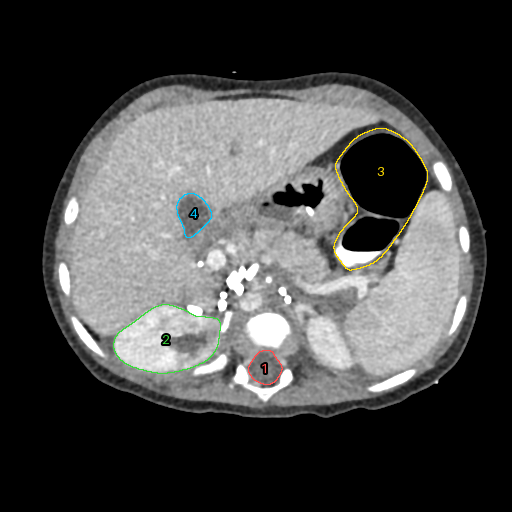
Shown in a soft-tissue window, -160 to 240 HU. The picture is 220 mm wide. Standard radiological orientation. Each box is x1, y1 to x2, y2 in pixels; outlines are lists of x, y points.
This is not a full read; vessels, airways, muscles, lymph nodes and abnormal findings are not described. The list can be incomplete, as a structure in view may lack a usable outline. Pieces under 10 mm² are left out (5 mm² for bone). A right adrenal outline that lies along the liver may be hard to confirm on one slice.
Pediatric CT, axial slice, male, 3 years old, contrast given.
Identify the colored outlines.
1: vertebral canal
2: right kidney
3: large bowel
4: gallbladder
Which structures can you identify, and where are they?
Liver: outline [242, 99, 279, 99, 354, 107, 369, 111, 379, 119, 376, 123, 349, 130, 311, 159, 239, 203, 215, 207, 195, 191, 180, 194, 175, 200, 175, 215, 183, 237, 200, 245, 196, 264, 209, 269, 218, 284, 185, 303, 163, 301, 152, 305, 111, 335, 98, 334, 83, 319, 74, 302, 69, 255, 86, 187, 103, 153, 125, 127, 148, 112, 177, 105]
Right kidney: outline [161, 304, 176, 306, 196, 316, 219, 320, 218, 344, 207, 360, 187, 369, 157, 373, 132, 367, 119, 359, 113, 348, 117, 333]
Gallbladder: x1=176 y1=193 x2=211 y2=237
Duodenum: x1=219 y1=196 x2=267 y2=229
Vertebral canal: x1=248 y1=350 x2=282 y2=384
Pancreas: outline [259, 227, 283, 230, 314, 245, 325, 260, 326, 272, 323, 279, 319, 282, 308, 281, 290, 271, 283, 270, 272, 256, 257, 250, 253, 244, 253, 237]
Stomach: outline [305, 166, 328, 170, 339, 182, 344, 200, 343, 211, 337, 224, 329, 232, 312, 239, 269, 225, 267, 205, 260, 193]
Left adrenal: x1=292 y1=302 x2=318 y2=330
Left kidney: x1=305 y1=316 x2=354 y2=369
Large bowel: outline [375, 128, 391, 130, 412, 145, 427, 170, 427, 181, 410, 217, 382, 256, 369, 265, 349, 270, 338, 259, 333, 246, 339, 232, 357, 212, 357, 207, 342, 185, 335, 163, 354, 138]
Spleen: outline [431, 190, 438, 190, 447, 197, 455, 218, 459, 248, 455, 309, 442, 334, 419, 360, 387, 375, 370, 375, 356, 361, 343, 322, 350, 310, 364, 301, 393, 269, 416, 208]
Bone: x1=59 y1=264 x2=70 y2=293; x1=65 y1=199 x2=78 y2=223; outline [73, 317, 80, 323, 91, 337, 101, 351, 102, 355, 91, 349, 79, 336, 72, 321]; x1=194 y1=354 x2=226 y2=373; outline [240, 365, 244, 367, 248, 375, 247, 383, 259, 388, 272, 388, 276, 386, 280, 382, 280, 377, 284, 370, 286, 369, 290, 371, 292, 377, 286, 385, 264, 400, 257, 393, 245, 387, 241, 383, 237, 383, 234, 380, 237, 368]; x1=247 y1=313 x2=289 y2=347; x1=369 y1=370 x2=414 y2=391; x1=434 y1=162 x2=451 y2=190; x1=449 y1=297 x2=466 y2=333; x1=459 y1=227 x2=469 y2=251
Body surface (skin): outline [324, 72, 365, 76, 405, 97, 441, 137, 467, 181, 483, 225, 486, 268, 475, 321, 456, 362, 433, 384, 399, 402, 325, 416, 249, 417, 181, 411, 101, 381, 82, 363, 64, 337, 47, 298, 42, 269, 44, 232, 52, 200, 63, 172, 85, 134, 121, 95, 153, 78, 203, 74, 262, 80]